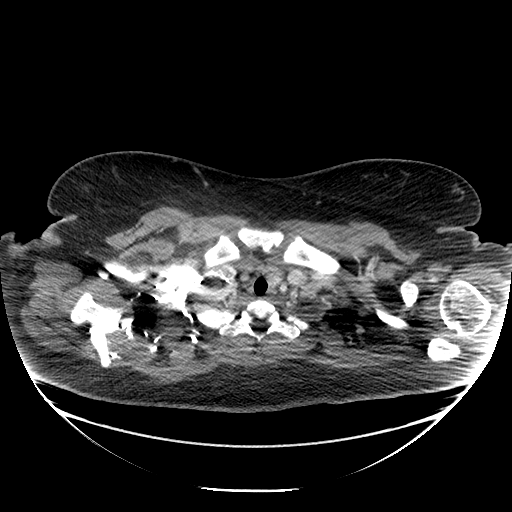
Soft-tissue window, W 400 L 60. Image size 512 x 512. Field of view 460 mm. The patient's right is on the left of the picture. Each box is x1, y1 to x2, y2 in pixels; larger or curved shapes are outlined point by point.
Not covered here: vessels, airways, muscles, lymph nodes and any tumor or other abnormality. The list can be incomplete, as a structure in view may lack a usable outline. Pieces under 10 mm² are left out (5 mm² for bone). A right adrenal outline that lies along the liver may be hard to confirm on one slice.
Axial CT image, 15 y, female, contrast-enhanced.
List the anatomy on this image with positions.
| Organ or tissue | Where |
|---|---|
| Spinal canal | outline [257, 321, 265, 322, 269, 325, 264, 331, 258, 333, 249, 324, 251, 322] |
| Right breast | outline [117, 151, 144, 151, 179, 158, 245, 178, 254, 191, 237, 203, 217, 208, 167, 205, 105, 217, 61, 216, 48, 209, 48, 195, 68, 168, 86, 158]; about 79.5 cm² on this slice |
| Left breast | outline [377, 158, 418, 160, 458, 173, 478, 195, 480, 219, 463, 231, 439, 239, 415, 240, 359, 219, 322, 217, 307, 208, 290, 186, 290, 180, 295, 176]; about 90.5 cm² on this slice |
| Skeleton | outline [85, 292, 89, 293, 97, 304, 105, 308, 107, 307, 120, 310, 121, 321, 118, 322, 119, 329, 105, 335, 109, 342, 107, 345, 110, 363, 107, 366, 104, 366, 101, 363, 99, 353, 90, 340, 90, 328, 92, 327, 92, 323, 88, 320, 77, 323, 71, 318, 71, 311]; outline [209, 308, 221, 312, 231, 312, 235, 310, 237, 311, 234, 318, 230, 322, 231, 324, 237, 322, 241, 318, 242, 313, 245, 311, 250, 317, 250, 321, 248, 324, 255, 335, 251, 335, 247, 332, 241, 332, 233, 336, 225, 332, 221, 333, 219, 327, 211, 327, 203, 323, 198, 318, 205, 309]; outline [221, 235, 226, 236, 237, 247, 239, 257, 224, 261, 218, 265, 211, 266, 207, 264, 204, 255, 218, 242]; outline [242, 228, 269, 233, 279, 232, 283, 236, 283, 238, 277, 246, 273, 244, 268, 251, 265, 251, 261, 245, 247, 245, 238, 236, 238, 233]; outline [257, 300, 263, 300, 271, 304, 278, 314, 278, 319, 281, 322, 293, 324, 294, 322, 292, 320, 289, 320, 288, 318, 293, 317, 304, 322, 307, 326, 305, 328, 299, 328, 298, 329, 300, 332, 291, 339, 278, 331, 271, 331, 268, 333, 268, 329, 272, 324, 269, 320, 272, 313, 267, 312, 261, 317, 253, 309, 249, 310, 247, 308, 251, 302]; x1=257 y1=336 x2=261 y2=339; outline [297, 236, 299, 236, 308, 245, 327, 254, 334, 259, 339, 266, 337, 270, 334, 273, 329, 273, 319, 269, 314, 269, 306, 265, 285, 261, 284, 253]; outline [377, 310, 380, 310, 391, 316, 399, 318, 405, 323, 405, 325, 402, 327, 395, 327, 387, 323, 379, 317]; outline [407, 281, 415, 285, 418, 290, 415, 301, 410, 306, 407, 306, 401, 292, 401, 286, 403, 283]; outline [438, 337, 441, 337, 449, 343, 456, 345, 460, 350, 458, 356, 452, 357, 447, 360, 432, 359, 428, 354, 429, 344, 434, 338]; outline [455, 280, 462, 280, 474, 286, 489, 301, 486, 315, 471, 339, 453, 335, 456, 334, 457, 331, 447, 326, 438, 308, 442, 294] |
| Outer skin contour | outline [123, 150, 177, 156, 257, 178, 295, 176, 368, 158, 429, 162, 465, 177, 481, 206, 476, 233, 488, 242, 511, 243, 511, 289, 500, 333, 488, 363, 470, 388, 433, 425, 421, 428, 413, 424, 380, 435, 329, 444, 264, 449, 195, 446, 124, 434, 69, 419, 34, 383, 19, 353, 2, 296, 0, 240, 4, 234, 20, 240, 36, 237, 52, 221, 47, 200, 61, 174, 85, 158] |